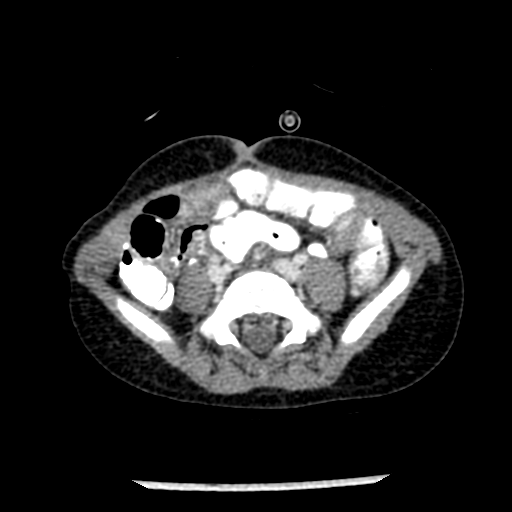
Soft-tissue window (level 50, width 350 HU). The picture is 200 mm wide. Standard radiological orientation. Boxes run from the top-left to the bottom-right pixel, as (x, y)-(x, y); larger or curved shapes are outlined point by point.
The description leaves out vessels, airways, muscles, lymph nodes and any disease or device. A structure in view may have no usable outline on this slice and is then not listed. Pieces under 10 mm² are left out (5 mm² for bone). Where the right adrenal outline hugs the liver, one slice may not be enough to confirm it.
Axial CT, male under 2 years old, IV and oral contrast given.
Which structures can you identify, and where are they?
The small intestine is at outline (220, 178) (225, 178) (235, 191) (217, 199) (210, 206) (206, 233) (213, 249) (206, 256) (189, 257) (179, 276) (172, 279) (157, 264) (132, 250) (128, 227) (146, 200) (158, 194) (187, 188) (196, 182); (327, 208)-(364, 257); about 11.1 cm² on this slice. The large intestine is at outline (125, 240) (127, 240) (129, 247) (137, 257) (156, 265) (170, 279) (173, 285) (173, 301) (166, 309) (153, 309) (144, 305) (124, 285) (118, 270) (120, 253); outline (245, 167) (259, 168) (309, 189) (349, 190) (356, 195) (357, 205) (336, 217) (327, 227) (317, 227) (289, 217) (287, 220) (297, 229) (299, 237) (296, 249) (279, 251) (258, 240) (243, 260) (233, 264) (209, 242) (208, 229) (212, 205) (236, 192) (227, 176); (347, 216)-(390, 295); about 19.7 cm² on this slice. Skeleton at outline (118, 299) (126, 302) (138, 311) (140, 311) (161, 327) (168, 335) (169, 340) (156, 341) (137, 328) (123, 315) (119, 309) (117, 305); outline (253, 271) (269, 272) (284, 279) (303, 306) (318, 319) (319, 325) (313, 332) (308, 330) (305, 333) (304, 341) (282, 347) (282, 342) (292, 329) (292, 322) (283, 315) (268, 311) (245, 313) (228, 324) (229, 330) (239, 344) (238, 347) (230, 343) (222, 345) (211, 334) (207, 335) (202, 331) (202, 325) (215, 311) (233, 281); outline (402, 269) (409, 273) (407, 285) (403, 290) (376, 315) (357, 339) (349, 343) (343, 341) (342, 335) (349, 323) (391, 283). Outer skin contour: outline (283, 134) (312, 138) (354, 156) (411, 193) (439, 219) (453, 243) (463, 277) (461, 318) (446, 355) (424, 377) (393, 393) (281, 409) (177, 401) (147, 393) (115, 377) (83, 345) (70, 316) (68, 282) (62, 268) (62, 257) (70, 239) (109, 202) (142, 162) (175, 142) (193, 136) (222, 135) (252, 144).